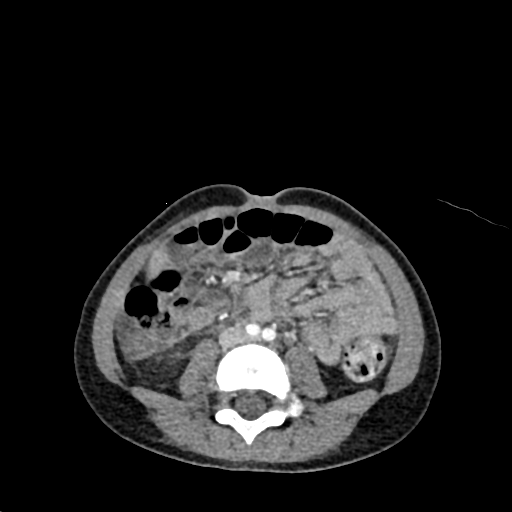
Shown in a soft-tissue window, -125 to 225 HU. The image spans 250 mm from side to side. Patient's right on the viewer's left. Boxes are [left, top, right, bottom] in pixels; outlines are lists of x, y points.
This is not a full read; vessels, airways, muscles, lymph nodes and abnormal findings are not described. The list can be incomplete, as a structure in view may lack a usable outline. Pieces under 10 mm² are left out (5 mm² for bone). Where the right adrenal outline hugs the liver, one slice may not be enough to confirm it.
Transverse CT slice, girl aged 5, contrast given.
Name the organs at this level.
Large bowel and small bowel.
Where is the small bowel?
Outline 256,206 309,216 358,244 381,276 395,312 395,330 390,334 366,334 351,339 340,349 339,361 335,365 325,364 312,352 296,318 258,324 235,320 223,311 207,325 191,330 189,324 195,303 184,287 184,274 176,265 167,264 147,276 153,253 168,238 192,224.
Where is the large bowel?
Outline 165,267 176,267 181,272 181,288 192,301 191,317 177,327 169,345 143,358 132,359 123,352 116,334 122,298 131,286 147,281; outline 366,336 376,336 382,340 386,351 386,360 381,371 375,376 366,381 356,382 351,380 344,372 341,362 341,351 347,344 358,338.
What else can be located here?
- Bone: outline 248,344 262,346 276,354 285,368 289,391 304,405 300,414 287,415 279,425 264,428 250,443 247,443 233,426 220,423 215,415 227,408 243,419 252,421 270,411 284,410 289,402 260,388 227,391 220,389 216,376 221,361 233,349
- Body surface (skin): outline 214,184 229,184 258,195 290,188 327,192 367,217 409,260 435,312 441,340 441,364 435,391 424,415 399,442 365,459 330,469 298,473 236,471 194,465 139,447 113,432 91,409 79,387 74,368 76,331 91,288 117,253 159,213 187,193